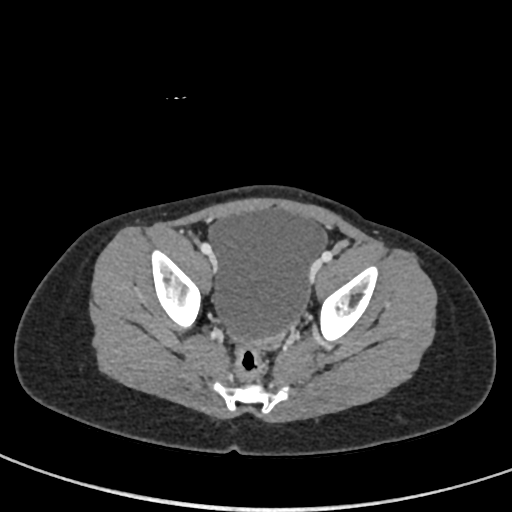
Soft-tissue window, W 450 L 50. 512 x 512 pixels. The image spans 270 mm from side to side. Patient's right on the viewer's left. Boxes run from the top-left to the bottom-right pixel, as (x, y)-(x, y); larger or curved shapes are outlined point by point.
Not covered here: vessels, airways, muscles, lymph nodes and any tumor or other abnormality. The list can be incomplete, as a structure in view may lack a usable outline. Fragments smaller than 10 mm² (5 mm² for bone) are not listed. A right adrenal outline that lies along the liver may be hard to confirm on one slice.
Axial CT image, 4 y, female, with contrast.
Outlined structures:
Large intestine: (235, 343)-(254, 355). The urinary bladder is at outline (261, 209) (281, 210) (307, 218) (324, 230) (327, 241) (309, 266) (309, 291) (301, 313) (275, 333) (257, 339) (240, 339) (226, 328) (218, 314) (216, 277) (219, 265) (209, 230) (222, 218). Rectum: (234, 348)-(261, 383). The uterus and cervix are at (257, 335)-(281, 350). Bones: (152, 250)-(200, 327); outline (217, 382) (224, 388) (244, 389) (249, 386) (259, 386) (262, 392) (273, 396) (286, 387) (287, 397) (276, 403) (266, 413) (262, 410) (264, 404) (261, 401) (244, 402) (237, 399) (233, 403) (235, 408) (231, 410) (228, 408) (225, 399) (214, 388) (214, 384); outline (372, 266) (377, 270) (377, 276) (365, 309) (345, 333) (334, 340) (327, 340) (320, 326) (320, 315) (324, 301) (358, 274). Skin surface at outline (256, 184) (292, 186) (336, 200) (375, 222) (416, 238) (459, 270) (479, 298) (495, 340) (494, 378) (489, 392) (476, 410) (439, 433) (403, 443) (341, 455) (265, 459) (201, 455) (127, 441) (68, 421) (41, 406) (27, 393) (14, 365) (14, 341) (20, 318) (43, 277) (82, 233) (104, 220) (140, 208).